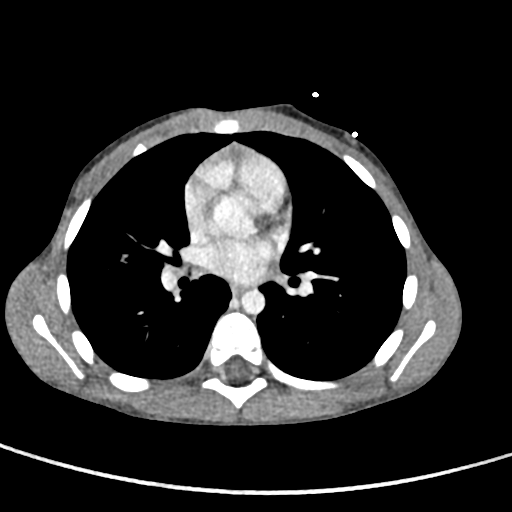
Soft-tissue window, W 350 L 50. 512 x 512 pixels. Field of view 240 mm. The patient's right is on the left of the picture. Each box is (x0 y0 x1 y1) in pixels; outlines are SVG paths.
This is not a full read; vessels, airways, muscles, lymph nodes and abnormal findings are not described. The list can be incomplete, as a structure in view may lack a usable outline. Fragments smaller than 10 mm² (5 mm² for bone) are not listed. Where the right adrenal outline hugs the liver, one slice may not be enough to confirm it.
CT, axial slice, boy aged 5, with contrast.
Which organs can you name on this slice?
Spinal canal, right lung, left lung, heart and esophagus.
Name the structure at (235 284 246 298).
Esophagus.
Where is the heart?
Outline M233 150L258 154L271 161L283 173L288 187L290 221L285 238L273 256L254 265L216 263L194 246L189 233L185 205V188L189 179L205 163Z.
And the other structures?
Spinal canal: (224 355 251 385)
Right lung: outline M196 134L232 137L199 161L183 183L187 242L177 247L161 237L154 245H148L128 231L123 232L139 247L163 258L158 273L159 283L175 304L182 301L183 292L194 281L198 282L205 276L223 281L229 298L211 328L199 360L189 370L171 377L133 375L106 361L76 318L68 257L93 203L125 166L169 140Z with a hole M104 242L120 251H129L128 259L132 263L118 264L119 254Z with a hole M143 323L151 326L145 345V329L139 327Z
Left lung: outline M253 132L304 140L342 162L380 200L403 251L405 276L397 318L375 352L360 367L345 375L331 379L299 377L279 367L264 348L258 328V317L268 304L262 289L264 286L273 284L285 296L307 298L316 295L315 280L337 283L341 277L313 269L288 273L282 268V258L294 230V194L286 173L275 159L239 140L241 134Z with a hole M316 237L323 250L318 256L295 252L301 243Z
Bones: outline M36 315H40L44 319L52 337L81 372L83 376L81 378L74 373L56 348L36 331L33 326V319Z; (57 275 69 312); outline M86 200H89V206L85 216L75 236L68 246L65 247V235L71 219L79 207Z; (72 331 92 363); (110 373 147 391); (134 144 145 155); outline M213 378H216L224 385L233 388L248 386L257 378H262L266 384L264 387L251 395L239 407H236L232 401L224 395L214 389L206 388L202 385L204 382Z; (210 312 261 366); (214 120 238 132); outline M270 364L284 374L291 377L313 382L330 383L334 386L322 389H303L296 387L277 379L269 367Z; (344 156 375 187); outline M397 330H401L402 332V336L398 346L384 363L381 365H377L375 362L376 354L384 342Z; outline M430 320L433 321L435 324L433 334L422 343L412 354L397 378L395 380H392L391 377L394 372L406 354L417 341L425 325Z; (393 216 409 247); (403 276 417 308)
Skin surface: outline M266 105L291 106L349 132L376 156L389 174L421 234L452 278L459 296V335L441 368L410 393L349 415L314 423L237 427H179L143 421L64 393L41 380L14 347L1 318V307L17 275L52 237L71 188L83 168L113 141L159 116L187 108L235 110Z